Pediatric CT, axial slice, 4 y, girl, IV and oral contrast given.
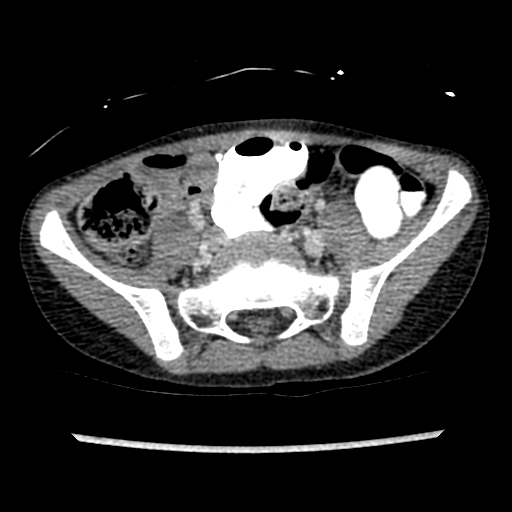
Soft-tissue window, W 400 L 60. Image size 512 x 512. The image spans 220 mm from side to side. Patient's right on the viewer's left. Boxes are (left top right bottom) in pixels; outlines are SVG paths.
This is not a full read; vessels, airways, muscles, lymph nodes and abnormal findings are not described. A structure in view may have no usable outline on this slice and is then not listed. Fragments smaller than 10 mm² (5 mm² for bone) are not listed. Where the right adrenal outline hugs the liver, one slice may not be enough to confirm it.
Anatomy:
Small intestine: outline M251 134L300 139L306 148L305 169L274 182L259 201L260 215L274 228L272 233L258 228L236 236L226 235L209 217L204 206L192 201L177 207L137 166L139 158L146 154L210 146Z; outline M373 167L387 168L399 177L406 172H411L425 186V196L419 210L391 237L375 236L367 227L356 203L357 182L364 172Z
Large intestine: outline M125 170L145 175L161 196L157 225L151 237V262L144 267H127L108 260L83 239L76 225L78 206L88 190L101 180Z; outline M306 143H343L376 150L398 161L403 166V171L397 174L384 165L376 164L353 176L336 172L321 186L313 205L300 222L288 228L274 227L262 216L261 204L278 182L295 178L304 171L307 164Z
Urinary bladder: (230 174 256 197)
Bones: outline M53 210L57 212L61 224L76 249L95 268L117 282L137 288H153L160 292L182 347L177 357L164 360L157 356L143 320L120 293L93 274L41 244V227L47 214Z; outline M272 258L308 274L323 278L331 276L337 280L339 285L332 309L324 320L288 337H280L298 316L293 308L274 306L232 310L225 316L226 325L249 340L237 342L218 333L196 329L183 318L178 307L181 292L208 285L239 261L258 267Z; outline M451 170L460 174L468 183L471 194L469 200L386 276L374 302L366 340L356 345L346 343L341 336V317L350 303L352 274L389 261L420 233L441 201Z
Skin surface: outline M266 119L316 120L368 135L438 146L459 154L474 167L489 201L487 244L471 289L440 332L404 360L365 377L239 389L192 388L143 379L91 359L63 340L40 312L20 260L22 221L37 193L65 174L178 130L215 122Z